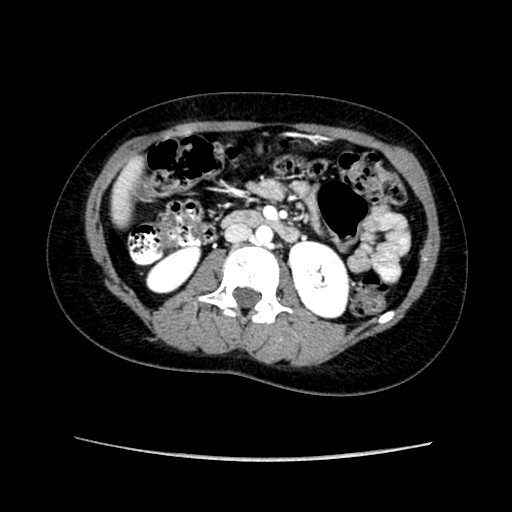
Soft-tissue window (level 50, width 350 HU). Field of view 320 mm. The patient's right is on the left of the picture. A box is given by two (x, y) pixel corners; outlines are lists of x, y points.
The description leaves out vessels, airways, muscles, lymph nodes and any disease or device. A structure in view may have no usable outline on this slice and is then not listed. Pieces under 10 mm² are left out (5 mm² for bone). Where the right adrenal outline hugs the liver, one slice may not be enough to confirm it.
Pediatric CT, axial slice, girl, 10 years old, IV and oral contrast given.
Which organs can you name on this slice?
Liver, large intestine, right kidney, duodenum, small intestine and left kidney.
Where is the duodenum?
Outline (239, 210) (256, 211) (264, 218) (273, 220) (283, 226) (294, 228) (298, 232) (297, 237) (294, 241) (287, 241) (281, 237) (274, 228) (264, 223) (253, 227) (242, 222) (235, 222) (222, 227) (222, 220) (233, 212); 3.5 cm².
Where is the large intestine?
Outline (187, 198) (194, 198) (200, 202) (201, 221) (213, 223) (216, 238) (204, 245) (168, 244) (161, 257) (156, 261) (147, 265) (137, 264) (132, 259) (127, 244) (132, 228) (138, 224) (155, 221) (157, 215) (166, 209) (166, 205) (170, 201) (183, 201); outline (190, 134) (200, 134) (222, 145) (238, 144) (242, 147) (243, 153) (234, 161) (227, 161) (222, 170) (181, 192) (145, 197) (141, 184) (152, 172) (146, 163) (147, 149) (160, 140) (180, 139); (257, 143)-(272, 155); outline (285, 153) (297, 154) (305, 159) (322, 157) (327, 160) (328, 166) (320, 175) (313, 179) (311, 179) (299, 169) (296, 169) (284, 175) (279, 175) (272, 169) (271, 164) (279, 155); outline (343, 151) (375, 152) (386, 169) (398, 174) (407, 194) (407, 201) (403, 205) (386, 202) (370, 205) (370, 212) (360, 225) (359, 240) (345, 254) (336, 246) (316, 201) (320, 184) (339, 177) (336, 157); outline (368, 273) (373, 273) (384, 280) (389, 285) (389, 290) (384, 294) (386, 301) (385, 309) (378, 313) (361, 318) (353, 315) (349, 311) (348, 307) (360, 278); 59.8 cm².
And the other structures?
- Liver: outline (137, 156) (140, 156) (143, 159) (143, 166) (139, 178) (131, 191) (129, 218) (126, 224) (121, 228) (114, 222) (112, 218) (112, 191) (114, 184) (124, 167) (132, 158); 5.1 cm²
- Right kidney: outline (190, 246) (197, 247) (200, 250) (200, 254) (195, 267) (188, 277) (177, 287) (168, 292) (155, 292) (150, 289) (146, 283) (146, 279) (151, 269) (170, 254); 6.2 cm²
- Small intestine: outline (263, 178) (269, 178) (286, 185) (295, 180) (305, 180) (309, 184) (316, 182) (317, 185) (313, 197) (317, 210) (319, 225) (324, 233) (319, 236) (314, 231) (310, 220) (310, 213) (307, 207) (293, 191) (289, 191) (282, 201) (276, 202) (257, 195) (246, 186) (246, 184) (250, 181) (256, 183); outline (384, 204) (388, 205) (392, 212) (401, 214) (409, 227) (409, 248) (398, 258) (401, 273) (398, 280) (393, 284) (372, 266) (366, 271) (354, 273) (347, 263) (348, 257) (356, 252) (362, 241) (362, 224) (371, 214) (372, 207); 18.1 cm²
- Left kidney: outline (301, 241) (318, 242) (329, 247) (345, 267) (348, 278) (347, 301) (344, 311) (336, 317) (326, 318) (315, 314) (302, 303) (298, 295) (289, 264) (289, 252) (294, 244); 13.9 cm²
- Bones: outline (243, 247) (262, 248) (268, 251) (277, 263) (279, 269) (275, 297) (280, 305) (291, 311) (278, 312) (270, 323) (255, 322) (252, 319) (258, 312) (255, 306) (262, 294) (250, 286) (238, 285) (232, 290) (231, 294) (236, 305) (227, 308) (235, 314) (232, 316) (224, 313) (224, 310) (216, 304) (199, 298) (218, 289) (222, 282) (227, 259); (379, 312)-(393, 322)
- Skin surface: outline (211, 92) (287, 92) (355, 102) (396, 118) (428, 147) (449, 183) (463, 221) (467, 244) (467, 285) (461, 315) (451, 337) (437, 356) (417, 374) (398, 385) (365, 395) (334, 397) (301, 393) (227, 373) (175, 371) (134, 363) (93, 343) (67, 318) (50, 284) (46, 241) (56, 202) (70, 174) (91, 146) (124, 118) (160, 102)